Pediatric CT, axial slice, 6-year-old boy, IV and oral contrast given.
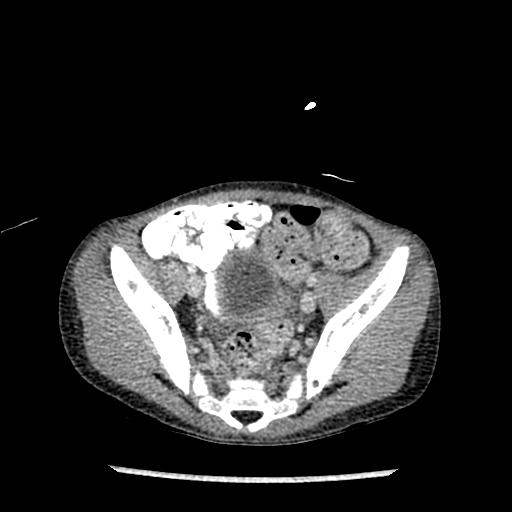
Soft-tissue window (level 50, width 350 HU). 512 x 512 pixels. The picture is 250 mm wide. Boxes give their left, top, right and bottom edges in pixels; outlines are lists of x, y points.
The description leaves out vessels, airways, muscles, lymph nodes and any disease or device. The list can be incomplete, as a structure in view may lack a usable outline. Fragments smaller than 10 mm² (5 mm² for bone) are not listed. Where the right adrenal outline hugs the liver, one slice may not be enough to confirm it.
Anatomy:
Small intestine at outline (232, 200) (256, 200) (267, 204) (272, 209) (273, 219) (258, 231) (253, 245) (233, 247) (218, 262) (219, 311) (214, 313) (204, 299) (205, 278) (199, 269) (177, 257) (152, 257) (142, 244) (141, 232) (148, 223) (172, 210). Rectum: outline (280, 318) (291, 319) (293, 325) (291, 337) (279, 354) (261, 372) (256, 375) (234, 375) (216, 363) (211, 348) (213, 339) (220, 330) (231, 324) (256, 324). The urinary bladder is at outline (236, 252) (254, 255) (275, 275) (280, 289) (280, 299) (276, 305) (264, 311) (241, 315) (230, 315) (225, 310) (220, 283) (220, 268) (223, 262). Large intestine: outline (294, 203) (324, 210) (335, 209) (344, 214) (367, 239) (369, 251) (366, 260) (348, 272) (332, 271) (317, 261) (305, 277) (302, 288) (298, 291) (291, 287) (258, 249) (256, 238) (274, 221) (277, 213). Skeleton: outline (114, 246) (123, 249) (148, 285) (167, 303) (175, 316) (190, 366) (187, 393) (170, 377) (146, 329) (124, 301) (116, 286) (110, 259); outline (197, 373) (202, 377) (206, 386) (206, 394) (219, 402) (233, 389) (230, 382) (239, 379) (261, 384) (261, 390) (271, 402) (279, 403) (285, 399) (292, 382) (297, 376) (300, 377) (301, 392) (298, 397) (292, 399) (297, 404) (294, 412) (273, 419) (264, 427) (254, 431) (251, 431) (247, 426) (263, 416) (264, 413) (261, 410) (231, 410) (230, 415) (242, 426) (239, 429) (226, 423) (218, 415) (201, 409) (199, 401) (204, 396) (196, 394) (193, 390) (194, 378); outline (404, 246) (408, 249) (405, 269) (394, 295) (353, 339) (328, 382) (307, 398) (307, 368) (326, 324) (357, 299) (378, 276) (394, 250). Outer skin contour: outline (236, 180) (279, 180) (315, 188) (400, 226) (423, 241) (437, 272) (441, 327) (433, 373) (423, 392) (412, 403) (378, 421) (321, 439) (289, 445) (228, 445) (181, 433) (143, 415) (93, 387) (74, 368) (60, 334) (58, 298) (68, 261) (84, 237) (112, 218) (138, 212) (197, 188).